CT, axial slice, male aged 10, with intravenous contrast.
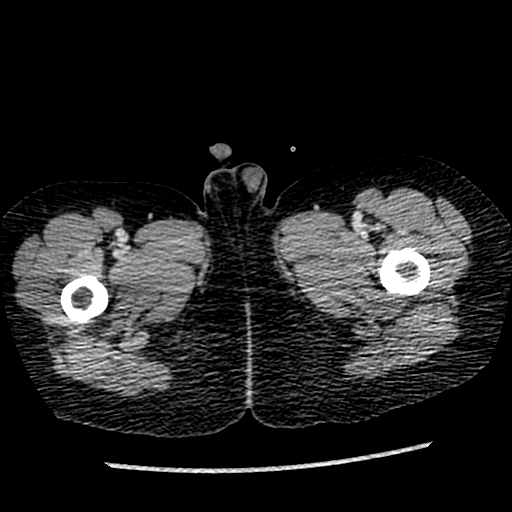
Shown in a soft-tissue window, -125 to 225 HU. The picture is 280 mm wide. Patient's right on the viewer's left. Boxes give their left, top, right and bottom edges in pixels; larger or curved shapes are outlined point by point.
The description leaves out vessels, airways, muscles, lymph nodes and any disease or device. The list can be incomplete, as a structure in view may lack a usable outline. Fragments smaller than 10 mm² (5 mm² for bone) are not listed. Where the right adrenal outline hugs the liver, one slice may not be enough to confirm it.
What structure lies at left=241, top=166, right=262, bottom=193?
Gonad (testis).
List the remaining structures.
Skeleton: left=60, top=274, right=108, bottom=322; left=379, top=248, right=430, bottom=294
Outer skin contour: outline (221, 153) (260, 168) (273, 192) (325, 166) (391, 154) (433, 158) (469, 179) (510, 221) (510, 299) (484, 366) (453, 389) (355, 424) (283, 429) (245, 418) (202, 438) (166, 440) (106, 431) (58, 416) (26, 368) (1, 298) (1, 218) (35, 190) (73, 180) (152, 182) (194, 196) (202, 189)